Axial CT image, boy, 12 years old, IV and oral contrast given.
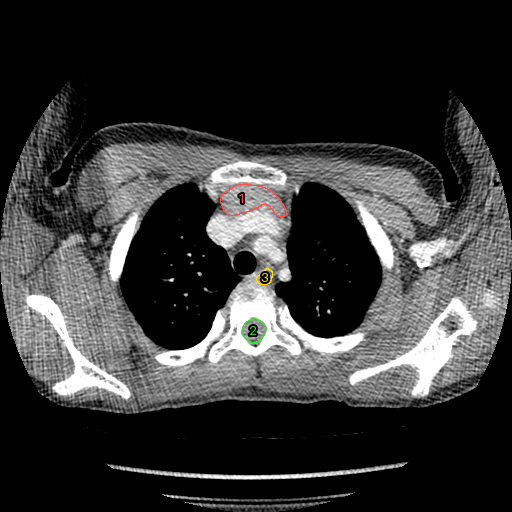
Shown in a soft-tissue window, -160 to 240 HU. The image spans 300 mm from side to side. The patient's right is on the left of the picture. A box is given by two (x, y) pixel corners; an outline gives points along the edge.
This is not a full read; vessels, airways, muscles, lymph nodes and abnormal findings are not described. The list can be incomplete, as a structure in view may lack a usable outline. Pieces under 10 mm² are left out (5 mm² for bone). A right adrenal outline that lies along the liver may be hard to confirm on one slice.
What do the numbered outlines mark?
1: thymus
2: spinal canal
3: esophagus
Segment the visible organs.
The spinal canal is at outline (253, 318) (260, 320) (266, 327) (264, 335) (260, 340) (256, 342) (248, 341) (241, 333) (242, 327) (245, 322). Right lung: outline (186, 184) (194, 186) (198, 195) (211, 203) (213, 209) (205, 223) (205, 235) (225, 251) (238, 281) (215, 311) (203, 337) (188, 347) (174, 349) (157, 343) (146, 332) (126, 300) (122, 276) (130, 247) (150, 209) (169, 190). The left lung is at outline (308, 184) (324, 186) (347, 203) (363, 229) (381, 270) (379, 284) (361, 319) (352, 329) (337, 335) (311, 333) (292, 316) (287, 302) (276, 291) (280, 284) (287, 284) (293, 278) (288, 259) (295, 227) (293, 212) (300, 191). The thymus is at outline (237, 184) (251, 184) (269, 189) (280, 199) (287, 214) (284, 216) (278, 216) (266, 204) (262, 204) (254, 209) (236, 215) (227, 214) (222, 208) (220, 196) (223, 192). The esophagus is at (256, 268)-(272, 284). Skeleton at outline (31, 295) (48, 297) (56, 304) (64, 317) (68, 336) (73, 346) (88, 361) (120, 381) (129, 392) (127, 398) (96, 385) (83, 387) (73, 393) (66, 394) (61, 394) (53, 388) (57, 383) (64, 381) (74, 373) (74, 360) (64, 340) (52, 323) (44, 315) (28, 305) (26, 298); outline (134, 214) (137, 215) (134, 231) (127, 247) (121, 271) (114, 280) (112, 279) (109, 269) (110, 257) (113, 246) (123, 226); outline (218, 312) (224, 319) (222, 329) (219, 334) (212, 339) (205, 347) (202, 356) (197, 357) (186, 364) (174, 366) (164, 364) (157, 360) (156, 356) (164, 352) (186, 350) (199, 344) (206, 338) (212, 329) (214, 320); outline (247, 287) (260, 288) (265, 291) (266, 296) (271, 297) (270, 301) (276, 315) (275, 323) (297, 342) (300, 349) (298, 354) (292, 354) (286, 347) (274, 344) (256, 355) (246, 354) (239, 349) (232, 348) (223, 353) (217, 361) (210, 361) (209, 353) (212, 347) (230, 329) (230, 312) (234, 299) (237, 294) with a hole (252, 316) (261, 320) (267, 328) (265, 335) (256, 348) (251, 346) (240, 332) (243, 324); outline (239, 161) (246, 163) (253, 162) (260, 165) (267, 164) (273, 169) (281, 171) (286, 176) (285, 183) (283, 185) (273, 186) (267, 184) (265, 187) (259, 187) (254, 183) (224, 183) (222, 181) (214, 182) (212, 180) (212, 173) (214, 171); outline (284, 307) (287, 308) (290, 317) (304, 332) (316, 338) (330, 339) (349, 336) (358, 333) (362, 334) (362, 338) (354, 346) (347, 350) (339, 350) (335, 352) (321, 352) (314, 349) (310, 345) (306, 346) (304, 343) (304, 339) (299, 337) (291, 329) (283, 326) (280, 321) (280, 314) (278, 309) (283, 309); outline (456, 298) (476, 322) (475, 328) (468, 334) (460, 334) (456, 337) (451, 346) (451, 356) (432, 377) (427, 393) (422, 394) (422, 391) (415, 395) (412, 393) (419, 379) (417, 371) (419, 369) (409, 363) (391, 366) (353, 384) (350, 382) (350, 377) (355, 372) (386, 364) (414, 348) (434, 320) (452, 299); outline (359, 203) (375, 219) (389, 241) (393, 256) (393, 261) (390, 267) (388, 267) (382, 261) (378, 251) (367, 232) (361, 216). Outer skin contour: outline (75, 78) (82, 78) (86, 85) (85, 124) (90, 131) (127, 122) (154, 122) (256, 143) (382, 144) (407, 150) (427, 160) (444, 174) (451, 188) (454, 182) (446, 156) (444, 126) (449, 106) (453, 103) (460, 105) (485, 143) (510, 212) (510, 300) (491, 355) (476, 383) (458, 397) (415, 408) (356, 407) (333, 401) (230, 400) (143, 413) (115, 413) (64, 407) (48, 399) (24, 364) (1, 299) (1, 212) (30, 135) (52, 101).